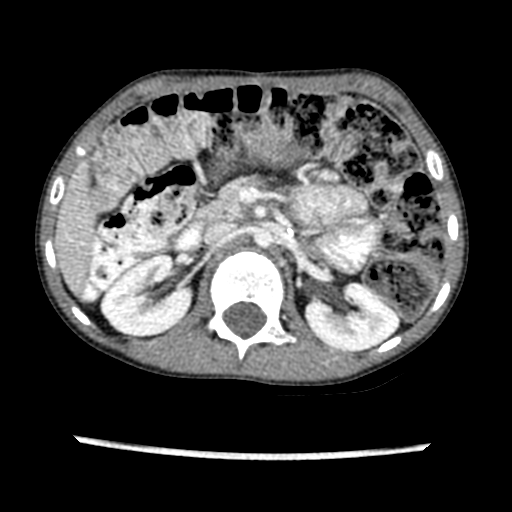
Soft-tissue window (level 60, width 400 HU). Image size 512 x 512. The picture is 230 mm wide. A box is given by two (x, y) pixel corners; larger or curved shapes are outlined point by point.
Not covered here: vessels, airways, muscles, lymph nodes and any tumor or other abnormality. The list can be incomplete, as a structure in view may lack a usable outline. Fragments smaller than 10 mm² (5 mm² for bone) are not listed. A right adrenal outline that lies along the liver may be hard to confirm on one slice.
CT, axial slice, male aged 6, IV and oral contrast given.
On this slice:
Liver: outline (84, 159) (89, 161) (94, 230) (84, 284) (81, 293) (77, 295) (68, 287) (62, 274) (56, 254) (55, 236) (64, 192) (75, 169)
Large intestine: outline (242, 83) (358, 97) (393, 116) (406, 130) (438, 194) (445, 232) (445, 262) (441, 277) (429, 303) (415, 322) (408, 323) (393, 305) (362, 280) (382, 230) (380, 216) (370, 200) (331, 160) (310, 158) (296, 139) (272, 130) (259, 131) (242, 139) (240, 153) (203, 148) (194, 159) (199, 180) (195, 211) (175, 234) (170, 247) (125, 268) (94, 302) (82, 301) (95, 233) (105, 218) (97, 210) (96, 177) (91, 163) (92, 150) (103, 131) (121, 114) (150, 97)
Right kidney: outline (158, 255) (171, 257) (172, 267) (162, 280) (148, 287) (149, 295) (155, 300) (180, 288) (189, 287) (192, 292) (189, 307) (177, 323) (161, 333) (147, 336) (121, 333) (103, 315) (102, 298) (107, 289) (126, 271)
Duodenum: outline (214, 200) (219, 203) (220, 213) (217, 217) (212, 219) (204, 229) (199, 246) (190, 252) (176, 252) (174, 250) (174, 246) (181, 231) (204, 206)
Stomach: (208, 153)-(232, 179); (246, 133)-(303, 166)
Pancreas: outline (252, 174) (261, 174) (266, 181) (266, 185) (243, 185) (239, 189) (237, 193) (238, 200) (242, 204) (248, 204) (252, 207) (252, 213) (249, 219) (244, 222) (239, 222) (232, 219) (224, 211) (219, 201) (218, 194) (220, 189) (227, 182) (241, 176); (297, 234)-(321, 257)
Spinal canal: (225, 303)-(263, 336)
Small intestine: outline (320, 169) (335, 171) (348, 186) (359, 191) (379, 220) (375, 245) (354, 273) (338, 270) (286, 210) (286, 198) (298, 180)
Left kidney: outline (351, 282) (364, 286) (398, 315) (398, 326) (389, 336) (360, 351) (349, 351) (328, 345) (317, 336) (306, 319) (306, 307) (313, 298) (327, 304) (339, 316) (348, 315) (352, 307) (344, 295) (344, 289)
Bones: (45, 241)-(55, 267); (50, 177)-(63, 204); (72, 307)-(89, 324); outline (251, 251) (267, 260) (279, 277) (282, 299) (278, 321) (282, 330) (295, 341) (289, 340) (280, 344) (271, 341) (253, 343) (240, 358) (236, 344) (220, 337) (215, 329) (209, 327) (216, 313) (211, 285) (214, 274) (224, 260) with a hole (240, 300) (253, 301) (267, 316) (264, 326) (246, 340) (235, 335) (221, 318) (222, 312) (228, 306); (378, 337)-(400, 352); (426, 151)-(442, 179); (432, 283)-(449, 310); (447, 214)-(458, 240)
Skin surface: outline (338, 67) (370, 70) (395, 83) (433, 130) (459, 184) (468, 232) (465, 276) (449, 312) (425, 341) (397, 361) (361, 378) (331, 386) (292, 388) (236, 380) (158, 375) (106, 355) (67, 326) (51, 304) (38, 272) (36, 215) (52, 164) (71, 135) (95, 110) (130, 82) (161, 70) (218, 69) (266, 73)